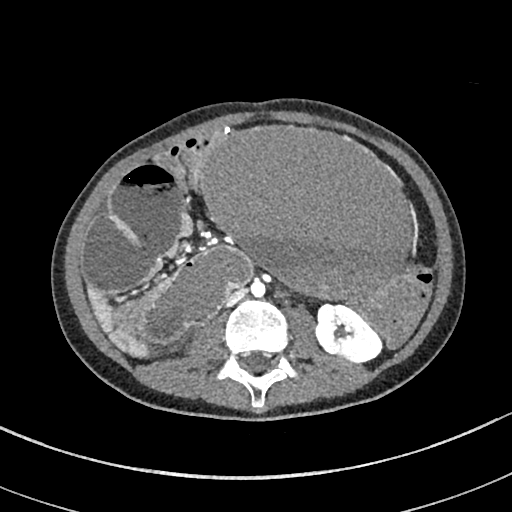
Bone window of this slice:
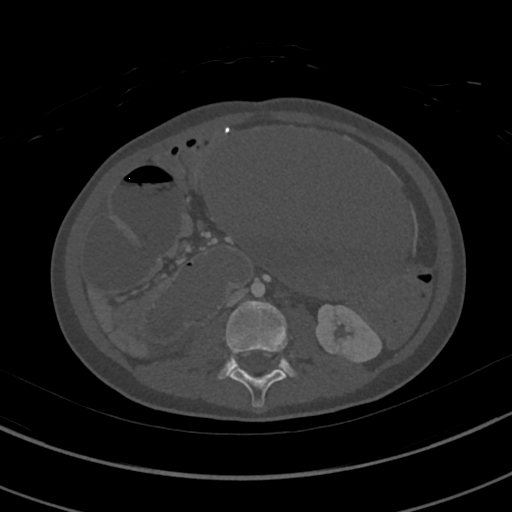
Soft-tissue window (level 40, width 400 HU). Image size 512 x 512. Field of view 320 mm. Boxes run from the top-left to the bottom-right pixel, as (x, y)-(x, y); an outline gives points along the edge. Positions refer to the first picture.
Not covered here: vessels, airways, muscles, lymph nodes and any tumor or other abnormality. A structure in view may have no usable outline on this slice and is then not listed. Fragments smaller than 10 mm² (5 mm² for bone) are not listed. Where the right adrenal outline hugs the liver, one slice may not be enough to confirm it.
Pediatric CT, axial slice, 9-year-old girl, contrast given.
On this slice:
| Label | Position |
|---|---|
| Small intestine | outline (144, 163) (161, 168) (174, 178) (193, 224) (193, 232) (189, 238) (179, 241) (175, 257) (172, 260) (166, 257) (156, 275) (141, 285) (117, 293) (108, 305) (116, 308) (148, 292) (200, 252) (206, 253) (214, 270) (231, 289) (221, 309) (200, 327) (186, 348) (173, 355) (153, 359) (134, 357) (109, 340) (92, 308) (79, 261) (82, 238) (94, 213) (118, 182) (134, 167); about 71.6 cm² on this slice |
| Large intestine | outline (223, 128) (231, 128) (232, 131) (223, 137) (203, 160) (197, 175) (198, 189) (195, 192) (183, 190) (177, 178) (170, 171) (150, 159) (156, 152) (174, 144) (200, 134); outline (411, 260) (431, 268) (432, 294) (423, 315) (408, 339) (400, 347) (389, 349) (380, 334) (349, 304) (365, 299) (401, 274); about 24.3 cm² on this slice |
| Stomach | outline (266, 126) (310, 128) (341, 137) (370, 154) (394, 177) (407, 203) (412, 232) (409, 258) (399, 272) (356, 299) (315, 297) (280, 281) (217, 224) (202, 195) (202, 168) (215, 148) (230, 135); about 106.7 cm² on this slice |
| Duodenum | (209, 245)-(252, 287); about 5.2 cm² on this slice |
| Left kidney | outline (325, 304) (332, 306) (344, 305) (360, 316) (381, 342) (381, 349) (378, 354) (367, 361) (355, 362) (327, 351) (319, 342) (315, 332) (318, 324) (317, 313); about 10.7 cm² on this slice |
| Skeleton | outline (231, 356) (234, 357) (241, 369) (253, 377) (261, 377) (276, 369) (282, 358) (287, 361) (295, 374) (292, 376) (287, 374) (283, 379) (272, 383) (265, 391) (263, 396) (263, 404) (261, 406) (254, 406) (252, 404) (252, 394) (241, 382) (232, 379) (229, 376) (221, 379) (218, 377); outline (248, 300) (269, 303) (283, 316) (286, 324) (286, 343) (283, 348) (278, 351) (251, 349) (236, 353) (232, 352) (225, 338) (228, 320) (230, 315) |
| Outer skin contour | outline (277, 98) (317, 100) (359, 114) (399, 136) (431, 168) (451, 203) (463, 241) (465, 286) (455, 327) (438, 353) (400, 387) (374, 401) (330, 413) (255, 422) (171, 413) (138, 403) (98, 377) (75, 353) (62, 331) (54, 307) (50, 278) (52, 253) (60, 226) (97, 170) (135, 138) (201, 106) |